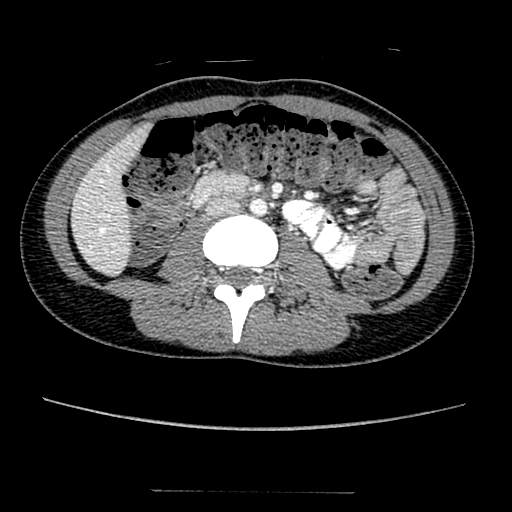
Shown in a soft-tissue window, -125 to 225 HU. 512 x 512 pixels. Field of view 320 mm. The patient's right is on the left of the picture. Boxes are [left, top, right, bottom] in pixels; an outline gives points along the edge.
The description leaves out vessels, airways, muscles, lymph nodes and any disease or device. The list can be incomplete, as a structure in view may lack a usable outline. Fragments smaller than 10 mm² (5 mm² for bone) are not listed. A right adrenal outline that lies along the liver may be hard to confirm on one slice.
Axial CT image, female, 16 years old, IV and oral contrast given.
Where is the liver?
Outline 148,121 152,123 149,133 121,173 131,240 128,260 116,275 107,275 92,267 76,247 71,226 72,203 86,173 118,141.
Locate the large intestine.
Outline 249,103 266,103 346,122 382,141 392,154 392,163 381,176 364,179 351,189 333,193 320,186 300,185 278,171 255,176 227,169 215,160 204,161 195,170 186,218 165,251 149,265 131,266 132,231 123,175 154,126 164,118; [341, 264, 402, 299].
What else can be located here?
Duodenum: [193, 171, 250, 209]
Small intestine: outline 394,168 403,170 405,181 415,189 425,215 424,246 407,275 387,262 355,262 334,269 314,250 308,236 282,217 281,207 285,202 311,200 323,206 346,232 369,235 378,227 382,197 378,193 366,198 358,187 367,180 380,180
Bones: outline 232,216 249,216 260,220 271,229 277,242 277,252 269,263 263,266 219,265 204,254 203,239 207,232 217,222; outline 220,284 231,286 238,297 242,294 242,290 250,284 261,285 264,289 264,296 261,299 254,301 249,307 242,325 239,340 237,342 234,342 232,339 233,334 229,308 222,300 218,299 214,295 214,290
Skin surface: outline 192,76 230,76 247,80 305,78 335,84 387,109 429,144 461,190 471,217 474,240 473,265 465,292 454,312 437,331 419,345 388,359 362,365 311,369 245,359 164,357 120,349 77,333 44,307 28,283 20,254 22,215 38,176 75,134 100,116 160,84